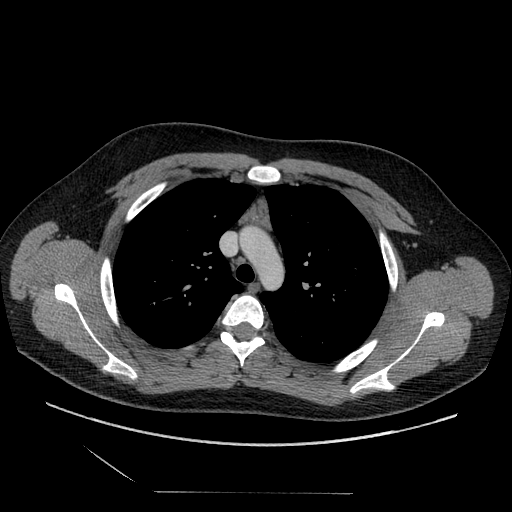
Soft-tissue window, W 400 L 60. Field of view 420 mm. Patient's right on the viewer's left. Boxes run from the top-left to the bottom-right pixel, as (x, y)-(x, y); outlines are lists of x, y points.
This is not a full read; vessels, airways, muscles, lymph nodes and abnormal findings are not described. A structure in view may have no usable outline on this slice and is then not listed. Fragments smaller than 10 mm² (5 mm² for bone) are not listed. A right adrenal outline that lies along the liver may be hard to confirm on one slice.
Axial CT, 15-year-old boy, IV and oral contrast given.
Anatomy:
The right lung is at outline (194, 180) (223, 180) (250, 186) (255, 191) (251, 202) (217, 240) (231, 277) (242, 289) (230, 296) (205, 334) (180, 347) (161, 347) (139, 335) (122, 316) (114, 290) (114, 261) (128, 225) (155, 200) with a hole (203, 251) (212, 253) (203, 256) (201, 254) with a hole (185, 283) (192, 286) (184, 297) (179, 291); 107.6 cm². Spinal canal at (234, 322)-(253, 339). Thymus at outline (259, 193) (262, 193) (265, 200) (269, 225) (266, 226) (249, 220) (239, 221) (240, 218) (251, 206); 3.7 cm². Esophagus: (247, 282)-(259, 292). The left lung is at outline (284, 185) (296, 188) (318, 186) (338, 192) (367, 223) (383, 261) (387, 296) (381, 314) (356, 347) (330, 361) (301, 359) (291, 352) (278, 338) (272, 318) (260, 298) (264, 292) (278, 291) (286, 279) (284, 251) (272, 226) (265, 193) (269, 186) with a hole (303, 281) (310, 283) (308, 290) (302, 288) with a hole (317, 281) (322, 284) (318, 288) (313, 286); 109.3 cm². Bones at outline (57, 284) (65, 284) (72, 290) (79, 312) (89, 330) (101, 346) (95, 341) (85, 328) (76, 309) (70, 303) (56, 298) (54, 288); outline (106, 259) (109, 263) (109, 269) (111, 274) (111, 284) (117, 322) (115, 322) (108, 313) (101, 292) (100, 275) (102, 266); outline (106, 351) (108, 351) (116, 358) (128, 365) (135, 372) (136, 376) (132, 378) (121, 373) (104, 369) (103, 367) (109, 361) (109, 356); outline (161, 184) (164, 185) (160, 192) (128, 220) (126, 218) (128, 211) (134, 202) (145, 192); outline (223, 332) (229, 333) (232, 338) (238, 343) (249, 342) (256, 337) (260, 337) (264, 342) (250, 352) (244, 358) (243, 364) (240, 364) (239, 358) (230, 347) (221, 340) (220, 335); (223, 296)-(263, 328); (248, 166)-(279, 181); outline (374, 340) (376, 343) (373, 349) (359, 363) (343, 371) (336, 370) (337, 366) (347, 356); outline (390, 364) (391, 365) (386, 372) (386, 379) (393, 386) (391, 389) (371, 386) (362, 387) (354, 392) (350, 391) (356, 383); outline (380, 232) (382, 232) (385, 235) (395, 258) (397, 266) (397, 282) (394, 288) (390, 282) (389, 275) (386, 269) (382, 253) (382, 247) (380, 244); outline (410, 347) (412, 347) (404, 356) (397, 361) (396, 360); outline (431, 312) (442, 313) (444, 316) (443, 323) (440, 326) (427, 327) (422, 332) (415, 343) (414, 342) (420, 333) (425, 317). Skin surface: outline (162, 122) (207, 124) (264, 138) (358, 142) (388, 150) (419, 167) (492, 239) (510, 265) (510, 290) (503, 318) (481, 373) (449, 395) (402, 415) (355, 423) (322, 423) (249, 413) (190, 415) (125, 407) (71, 387) (26, 357) (14, 338) (2, 295) (1, 234) (33, 199) (110, 140) (139, 126).